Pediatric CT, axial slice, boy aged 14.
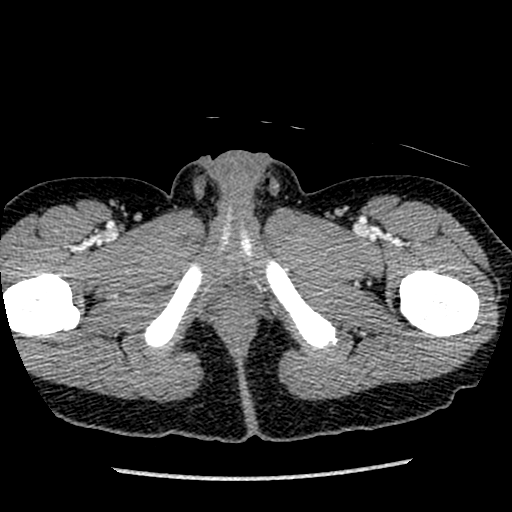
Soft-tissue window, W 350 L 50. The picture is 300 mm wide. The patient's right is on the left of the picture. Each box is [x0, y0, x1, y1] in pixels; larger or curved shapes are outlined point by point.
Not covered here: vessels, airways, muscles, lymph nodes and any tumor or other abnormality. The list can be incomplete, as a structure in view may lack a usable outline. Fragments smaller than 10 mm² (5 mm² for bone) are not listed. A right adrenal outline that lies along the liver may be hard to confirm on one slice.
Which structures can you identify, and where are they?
- Right proximal femur: outline 47,275 55,276 69,287 71,303 78,311 77,325 64,331 42,334 13,330 7,318 4,293 16,284
- Rectum: [229, 328, 247, 346]
- Left proximal femur: outline 422,271 456,280 477,295 477,314 470,328 456,335 441,336 421,329 402,316 402,281 407,276
- Other bones: outline 191,265 194,265 199,270 201,274 200,283 188,302 181,316 182,318 178,322 172,336 164,344 160,346 153,346 146,341 146,330 151,322 165,309 178,288 179,283 187,271 192,267; outline 271,261 283,269 303,301 334,328 334,336 337,339 334,344 330,341 322,347 313,346 308,343 299,332 290,313 274,293 266,276 266,270
- Skin surface: outline 231,150 267,154 289,167 309,189 363,176 404,174 437,180 463,196 511,248 510,298 495,345 477,381 443,409 415,421 372,431 291,442 250,439 240,443 216,443 175,436 151,439 126,437 79,427 59,417 30,376 1,303 2,212 16,195 47,180 120,176 165,186 190,162